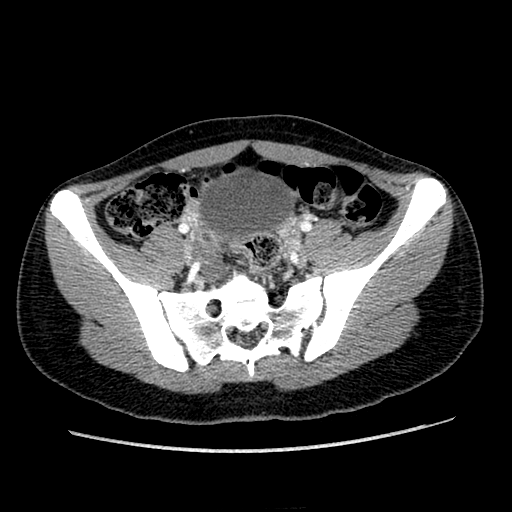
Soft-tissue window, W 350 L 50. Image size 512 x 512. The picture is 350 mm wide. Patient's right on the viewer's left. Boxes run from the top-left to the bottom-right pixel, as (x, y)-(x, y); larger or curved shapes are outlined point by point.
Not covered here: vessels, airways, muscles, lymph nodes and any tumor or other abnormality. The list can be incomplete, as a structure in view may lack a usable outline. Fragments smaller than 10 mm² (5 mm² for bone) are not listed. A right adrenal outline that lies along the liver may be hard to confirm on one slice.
Transverse CT slice, 15 y, female, with intravenous contrast.
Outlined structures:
| Label | Position |
|---|---|
| Large bowel | outline (160, 171) (179, 173) (197, 188) (197, 197) (188, 204) (184, 217) (180, 221) (159, 225) (150, 234) (139, 239) (128, 237) (114, 229) (104, 215) (107, 202) (149, 174); (227, 232)-(282, 273); outline (261, 159) (298, 165) (350, 166) (380, 192) (383, 198) (381, 210) (368, 224) (350, 227) (342, 221) (337, 206) (327, 210) (318, 209) (301, 201) (279, 177) (258, 171) (255, 164) |
| Gonad | (191, 230)-(225, 278) |
| Bladder | outline (244, 171) (264, 174) (283, 183) (292, 197) (291, 214) (284, 223) (272, 230) (255, 231) (239, 239) (218, 237) (207, 231) (199, 220) (199, 195) (212, 181) |
| Small bowel | (201, 176)-(211, 184); (220, 161)-(238, 174) |
| Bone | outline (424, 178) (432, 178) (441, 184) (445, 191) (444, 203) (370, 277) (354, 301) (336, 343) (307, 361) (304, 356) (314, 326) (302, 327) (297, 355) (282, 345) (277, 349) (279, 353) (256, 359) (252, 375) (247, 369) (248, 359) (244, 363) (221, 359) (216, 353) (207, 363) (200, 364) (175, 333) (173, 336) (182, 348) (187, 368) (178, 371) (158, 363) (151, 354) (125, 292) (104, 265) (79, 244) (50, 209) (58, 192) (69, 190) (74, 193) (95, 238) (117, 269) (130, 281) (149, 285) (158, 293) (197, 295) (217, 290) (235, 275) (243, 275) (263, 289) (267, 304) (274, 309) (284, 304) (292, 286) (319, 276) (322, 306) (314, 321) (319, 326) (326, 311) (324, 278) (334, 272) (357, 269) (371, 263) (392, 240) (407, 211) (416, 183) with a hole (211, 298) (222, 303) (222, 312) (217, 318) (211, 318) (205, 311) (205, 305) with a hole (260, 321) (268, 323) (268, 331) (252, 350) (228, 341) (224, 331) (227, 326) (249, 330) |
| Body surface (skin) | outline (264, 114) (300, 116) (327, 124) (384, 152) (433, 170) (452, 187) (475, 234) (484, 289) (481, 325) (459, 358) (440, 377) (411, 393) (365, 409) (307, 423) (260, 421) (189, 427) (137, 419) (75, 397) (46, 377) (22, 346) (16, 319) (16, 290) (28, 235) (48, 195) (66, 180) (108, 164) (181, 126) (214, 118) |